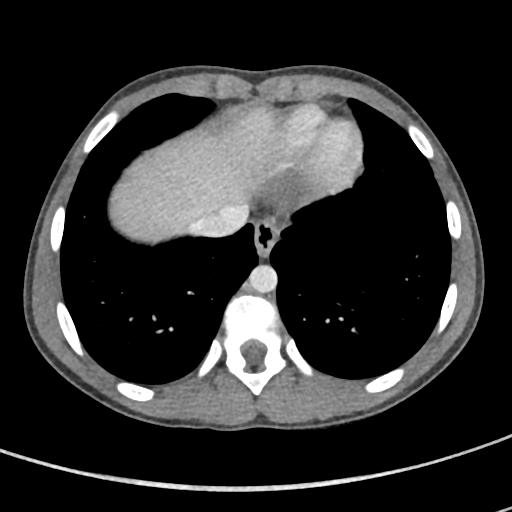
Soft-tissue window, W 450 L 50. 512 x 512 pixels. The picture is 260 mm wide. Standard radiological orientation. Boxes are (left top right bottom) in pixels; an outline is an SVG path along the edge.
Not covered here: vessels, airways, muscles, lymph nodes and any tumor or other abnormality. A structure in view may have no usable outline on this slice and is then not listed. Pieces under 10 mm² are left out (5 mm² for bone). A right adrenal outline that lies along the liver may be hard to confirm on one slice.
Axial CT, 8 y, boy, with contrast.
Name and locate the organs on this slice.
- Spinal canal: (243 344 263 363)
- Right lung: outline M167 94L203 98L212 107L192 125L139 149L119 170L103 202V217L109 231L131 246L151 249L186 238H227L251 225L257 262L227 300L217 330L199 362L175 379L145 383L125 379L109 371L84 346L64 298L60 254L68 203L90 153L138 107Z with a hole M168 325L174 327L172 332H153Z; 72.7 cm²
- Left lung: outline M351 99L396 124L427 161L445 207L449 235L447 288L427 338L398 365L367 377H339L327 373L315 367L300 352L280 314L278 272L270 260L282 233L295 224L299 214L341 198L364 175L366 142L364 131L349 103Z; 80.2 cm²
- Heart: outline M302 103L330 108L350 118L357 127L362 146L361 163L351 183L338 192L315 194L252 173L254 151L272 114L280 108Z; 20.2 cm²
- Esophagus: (254 219 275 256); 1.6 cm²
- Liver: outline M256 101L267 102L272 109L249 159L250 174L262 183L245 204L235 203L207 213L195 219L180 234L156 243L134 241L113 227L108 214L112 188L135 160L234 106Z; 34.6 cm²
- Bones: (50 208 64 250); outline M59 303L65 307L71 318L81 349V354L78 353L70 345L62 331L57 317V306Z; outline M112 112L116 114L114 124L88 151H85L84 145L92 130L102 119Z; (118 383 153 401); (199 340 221 375); outline M250 295L260 297L272 305L276 316L273 330L280 339L279 354L285 363L269 378L258 394H255L230 371L226 364L227 352L224 346L227 337L225 319L228 306L234 299Z with a hole M250 338L258 339L267 346L264 360L266 369L255 374L243 371L245 361L239 349Z; (286 340 311 374); outline M400 369L402 370L401 377L390 387L377 392H370L367 390L366 386L370 382L390 372Z; (409 126 432 157); outline M452 284H454L456 287V302L452 314L447 323L441 330H439L442 306L448 289Z; (447 202 460 237)
- Skin surface: outline M200 65L249 70L328 65L361 72L401 96L426 123L453 164L471 204L481 242L484 289L479 317L456 357L426 385L390 409L344 425L300 431L257 428L220 432L156 427L126 417L78 389L58 373L36 347L24 315V275L36 220L62 163L92 118L121 88L159 70Z